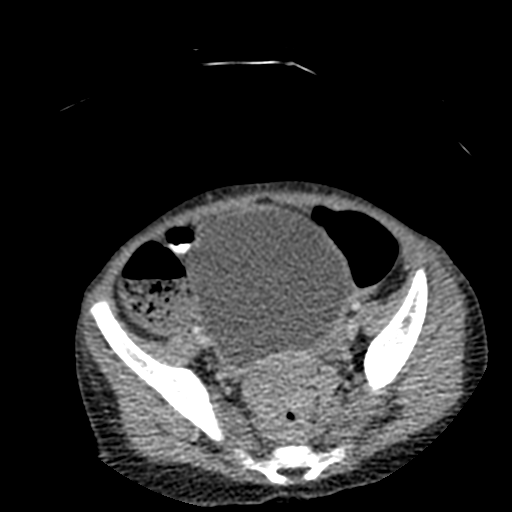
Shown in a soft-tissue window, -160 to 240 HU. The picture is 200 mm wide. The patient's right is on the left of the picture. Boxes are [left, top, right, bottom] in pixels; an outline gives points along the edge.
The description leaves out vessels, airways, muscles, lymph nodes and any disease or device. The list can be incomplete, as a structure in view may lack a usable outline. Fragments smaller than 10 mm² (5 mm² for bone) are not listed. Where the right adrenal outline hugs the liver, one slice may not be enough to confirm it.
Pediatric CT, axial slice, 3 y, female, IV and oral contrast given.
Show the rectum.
Outline 293,359 327,364 341,380 341,398 330,427 320,436 301,443 277,441 258,432 250,420 243,398 243,383 250,373 268,364.
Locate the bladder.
Outline 245,207 289,212 311,223 337,252 347,275 348,292 339,324 319,347 240,369 220,358 206,338 196,309 188,259 214,221 230,211.
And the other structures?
Large bowel: outline 149,239 160,240 173,249 183,263 189,285 189,318 183,327 168,334 154,334 137,328 124,313 120,302 119,279 122,267 131,253
Small bowel: outline 189,218 199,218 203,220 203,229 197,240 186,251 180,252 174,248 166,239 163,235 163,232 173,224; outline 307,203 357,208 383,220 397,234 402,247 401,256 387,277 369,289 357,290 344,260 325,232 305,214 288,206
Bone: outline 104,301 121,329 144,353 168,366 185,368 199,380 208,394 208,401 221,434 219,439 211,437 176,410 114,351 91,312 95,304; outline 288,446 304,446 309,450 308,454 316,455 329,455 334,450 342,448 343,455 340,456 339,460 328,464 312,479 305,478 305,475 311,468 304,464 295,466 281,464 275,471 280,476 286,478 283,483 271,481 263,472 257,469 244,469 242,462 248,456 250,456 254,462 261,462 264,467 268,462 276,457 274,454 276,450; outline 419,270 425,276 427,287 427,302 420,332 404,364 392,380 375,389 370,385 365,372 365,356 372,341 401,307 412,280
Body surface (skin): outline 274,180 297,180 334,188 440,246 463,273 477,297 487,334 487,357 475,386 451,420 420,451 383,477 360,487 280,510 202,510 135,481 115,469 102,456 90,430 76,379 76,322 82,299 94,277 173,208 214,188